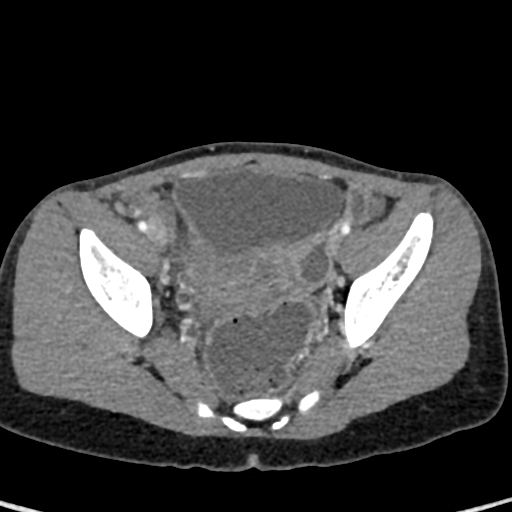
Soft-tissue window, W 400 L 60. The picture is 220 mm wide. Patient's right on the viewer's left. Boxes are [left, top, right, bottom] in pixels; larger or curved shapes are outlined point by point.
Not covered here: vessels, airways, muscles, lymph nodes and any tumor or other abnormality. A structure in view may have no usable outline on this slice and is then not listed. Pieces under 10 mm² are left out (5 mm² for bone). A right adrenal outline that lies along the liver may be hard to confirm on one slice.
Axial CT, male, 6 years old, with contrast.
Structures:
- Small intestine: outline 130,191 150,191 166,198 173,207 175,215 174,222 172,224 168,224 156,213 149,213 138,217 131,215 126,208 123,200 123,194; outline 189,231 204,251 216,262 228,263 241,259 247,262 247,276 243,286 237,292 224,297 217,297 203,293 194,285 187,266 187,240
- Large intestine: outline 326,234 329,235 330,274 326,282 309,295 317,313 315,327 308,343 291,359 283,338 265,315 272,303 286,294 277,274 277,257 281,252; outline 353,185 364,188 374,195 382,196 385,200 385,208 383,213 359,224 351,224 347,222 343,216 346,209 346,191 349,187
- Urinary bladder: outline 238,167 260,167 329,182 341,192 339,211 321,233 303,242 229,261 217,260 204,248 178,209 172,189 182,178
- Rectum: outline 236,313 262,318 283,342 289,355 290,374 281,389 246,399 230,399 212,382 204,361 206,339 216,321
- Skeleton: outline 83,229 91,230 114,255 138,271 149,284 152,322 145,335 137,336 122,327 100,305 87,286 80,261 80,234; [198, 403, 212, 417]; [222, 417, 245, 431]; outline 254,399 277,399 280,401 281,404 279,408 272,414 260,419 245,417 234,410 238,404; [272, 417, 287, 429]; [300, 392, 318, 411]; outline 420,213 428,213 432,219 432,235 421,267 376,330 364,342 367,345 362,343 350,347 343,326 344,311 352,284 378,266 399,245
- Outer skin contour: outline 234,141 314,146 386,168 432,175 460,192 477,214 489,239 497,271 503,321 511,348 510,392 488,420 415,449 354,463 286,471 239,472 115,461 61,449 1,430 1,250 25,216 45,196 64,185 186,148